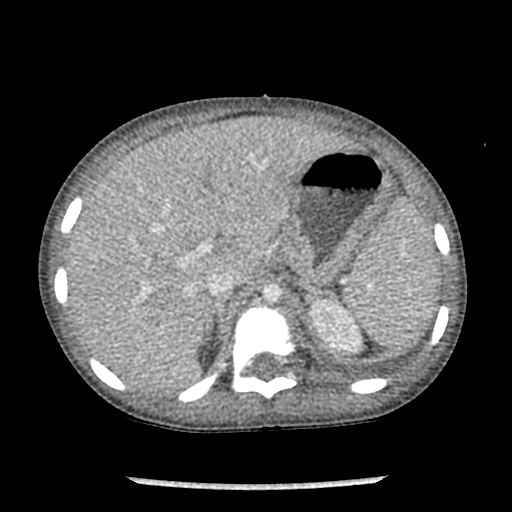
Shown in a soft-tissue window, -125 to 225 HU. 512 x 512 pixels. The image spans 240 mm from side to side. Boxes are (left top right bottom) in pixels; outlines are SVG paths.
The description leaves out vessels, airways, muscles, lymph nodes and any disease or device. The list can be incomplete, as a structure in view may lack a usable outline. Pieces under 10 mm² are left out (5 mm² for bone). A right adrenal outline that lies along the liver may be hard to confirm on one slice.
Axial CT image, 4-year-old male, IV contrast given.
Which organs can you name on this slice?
Spinal canal, liver, spleen, stomach, right adrenal gland, left adrenal gland and left kidney.
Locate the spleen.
Outline M398 196L415 203L427 223L437 251L439 279L435 303L425 326L412 342L394 348L379 344L366 329L349 306L342 281Z.
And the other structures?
Spinal canal: (250 352 281 379)
Liver: outline M255 116L304 122L364 147L321 149L300 159L289 176L279 236L261 263L249 273L234 267H222L209 269L203 274L200 283L209 296V303L193 352L200 370L197 381L178 392L131 386L87 346L72 315L68 295L69 258L78 220L104 180L137 148L200 126Z
Stomach: outline M329 151L383 156L393 172L396 188L341 271L328 283L314 285L291 265L285 247L284 225L291 183L299 165L307 158Z
Right adrenal gland: (206 300 225 339)
Left adrenal gland: (305 289 337 305)
Left kidney: (310 299 362 354)
Bones: (54 268 67 302); (61 198 81 232); (91 359 124 389); outline M214 374L215 377L213 382L201 397L190 401H183L179 398L182 392Z; outline M259 307L275 310L283 317L289 336L286 342L292 345V350L285 355L265 350L255 353L248 360L249 363H246L239 372L241 378L255 377L264 382L276 377L286 378L291 372L295 377V384L289 388L280 389L269 397L257 391H236L233 387L235 375L233 350L236 342L237 323L242 314L251 308Z; (351 378 386 393); (431 306 448 343); (434 224 449 254)
Skin surface: outline M225 96L305 98L340 106L364 116L403 143L427 168L447 198L457 222L465 259L467 296L463 323L453 351L441 371L420 394L399 409L373 421L334 427L232 433L176 431L142 423L113 407L84 381L63 352L46 317L38 282L42 231L63 182L98 141L125 122L163 106Z